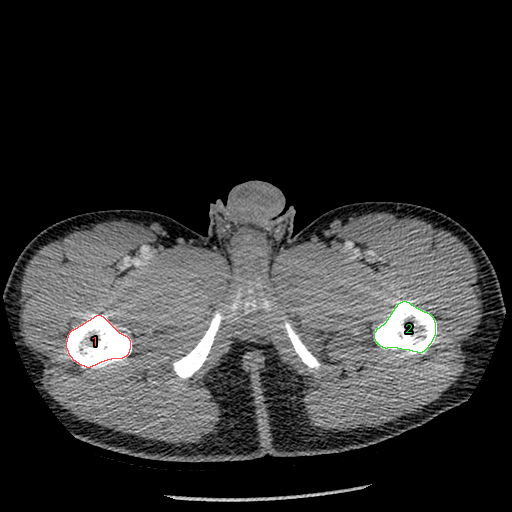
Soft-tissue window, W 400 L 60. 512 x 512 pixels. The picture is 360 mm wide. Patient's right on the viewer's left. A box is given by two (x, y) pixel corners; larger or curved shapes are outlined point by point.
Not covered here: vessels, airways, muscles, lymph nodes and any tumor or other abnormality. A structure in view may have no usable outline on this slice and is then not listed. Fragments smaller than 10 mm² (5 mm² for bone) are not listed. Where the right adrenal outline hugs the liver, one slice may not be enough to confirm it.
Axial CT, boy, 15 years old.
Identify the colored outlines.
1: right proximal femur
2: left proximal femur
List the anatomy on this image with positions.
Right proximal femur: outline (96, 315) (103, 316) (120, 333) (127, 336) (130, 340) (130, 349) (128, 354) (122, 358) (112, 358) (86, 367) (72, 359) (66, 348) (66, 341) (71, 330)
Left proximal femur: outline (402, 301) (409, 302) (429, 313) (434, 319) (435, 335) (428, 347) (422, 352) (396, 347) (385, 348) (380, 346) (374, 339) (376, 329) (386, 321) (397, 304)
Other bones: (100, 361)-(108, 366); outline (216, 316) (219, 317) (219, 324) (204, 361) (189, 376) (180, 376) (175, 368) (176, 362) (185, 357) (200, 342); outline (289, 329) (293, 331) (305, 349) (315, 359) (316, 364) (314, 366) (308, 365) (296, 352) (288, 334)
Outer skin contour: outline (252, 181) (266, 182) (277, 188) (299, 226) (305, 226) (335, 208) (360, 202) (415, 204) (439, 212) (461, 225) (488, 257) (503, 297) (503, 318) (495, 344) (470, 394) (460, 404) (419, 427) (370, 447) (332, 455) (261, 457) (237, 462) (164, 462) (113, 453) (78, 438) (39, 391) (12, 332) (4, 304) (4, 288) (22, 251) (48, 227) (73, 216) (103, 210) (154, 212) (200, 232) (207, 226) (210, 211) (216, 203) (236, 186)